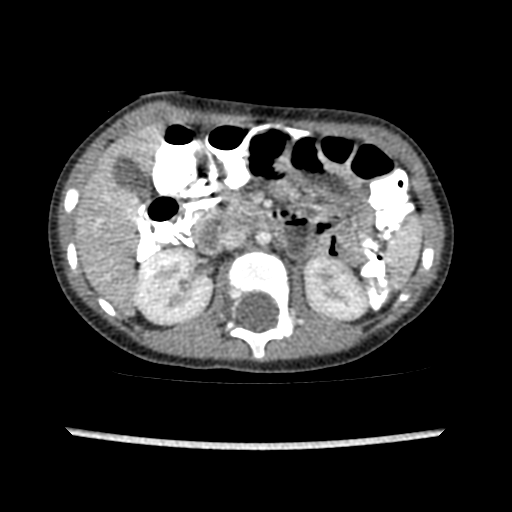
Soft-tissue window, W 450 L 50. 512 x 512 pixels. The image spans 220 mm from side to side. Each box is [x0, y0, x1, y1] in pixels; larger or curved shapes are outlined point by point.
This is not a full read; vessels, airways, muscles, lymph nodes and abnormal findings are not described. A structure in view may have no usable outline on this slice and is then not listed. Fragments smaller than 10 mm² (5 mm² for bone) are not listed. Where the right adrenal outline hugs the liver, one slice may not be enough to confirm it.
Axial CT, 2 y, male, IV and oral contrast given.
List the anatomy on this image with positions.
| Label | Position |
|---|---|
| Liver | outline 157,122 160,123 158,147 149,169 144,169 129,156 118,156 111,163 113,182 137,198 134,312 127,315 91,284 84,271 75,238 76,211 84,188 109,145 126,134 |
| Gallbladder | outline 120,157 131,158 135,160 142,169 146,178 146,186 142,194 130,193 119,187 115,182 113,178 113,163 117,158 |
| Large intestine | outline 173,119 208,124 276,122 308,130 311,135 294,139 290,132 274,125 253,133 245,154 250,173 248,181 234,189 225,184 214,190 221,199 195,222 192,229 194,245 189,247 181,242 167,242 142,261 137,261 135,256 140,237 138,210 143,202 158,194 152,182 152,169 155,154 162,144 162,128; outline 398,168 403,169 408,175 407,195 415,205 415,210 404,219 386,244 385,261 391,291 374,311 370,306 366,284 359,270 359,265 367,258 361,247 358,231 361,229 369,233 370,226 376,225 376,213 369,203 372,193 369,188 370,181 390,176 |
| Right kidney | outline 176,247 193,250 197,258 193,270 172,301 178,303 193,280 201,274 211,278 211,294 207,305 197,316 177,323 158,324 143,314 136,301 138,270 148,257 |
| Duodenum | outline 278,208 295,212 309,221 310,228 305,251 300,257 290,257 287,254 283,238 275,229 270,227 259,228 239,223 224,230 223,246 219,253 208,253 197,246 196,226 208,213 230,212 253,216 265,214 |
| Small intestine | outline 270,128 286,132 294,142 311,138 314,128 329,133 363,136 387,149 397,160 390,174 367,181 369,193 366,202 374,218 366,229 359,227 356,230 364,258 356,265 335,255 313,255 319,239 315,236 308,248 312,223 306,215 294,209 279,206 258,213 214,209 223,199 220,190 235,191 250,181 252,173 247,160 250,140 255,134 |
| Spinal canal | outline 251,293 261,293 269,296 275,303 275,315 271,322 265,327 255,329 248,328 244,326 238,319 238,307 240,301 246,295 |
| Left kidney | outline 324,256 340,260 353,273 366,300 365,310 359,316 349,320 331,318 318,312 308,302 304,275 306,263 313,258 |
| Spleen | outline 411,216 417,216 421,219 419,251 413,269 406,282 401,288 395,289 392,285 390,276 387,248 390,240 |
| Bones | [64, 189, 78, 211]; [67, 243, 77, 269]; [99, 299, 115, 315]; [228, 322, 233, 328]; outline 251,252 272,255 282,263 287,278 287,311 292,319 292,332 280,339 268,340 263,346 264,354 261,357 254,355 251,346 244,339 230,333 237,327 254,333 262,333 275,328 278,323 278,305 267,292 253,289 242,291 236,297 231,294 235,288 230,283 230,270 239,257; [400, 294, 408, 301]; [422, 248, 433, 269] |
| Skin surface | outline 162,91 270,106 355,111 385,120 404,132 420,148 435,171 452,219 453,245 449,267 430,303 366,355 335,367 301,373 249,374 166,366 141,359 106,339 72,306 56,277 48,239 52,195 67,161 97,127 134,99 |